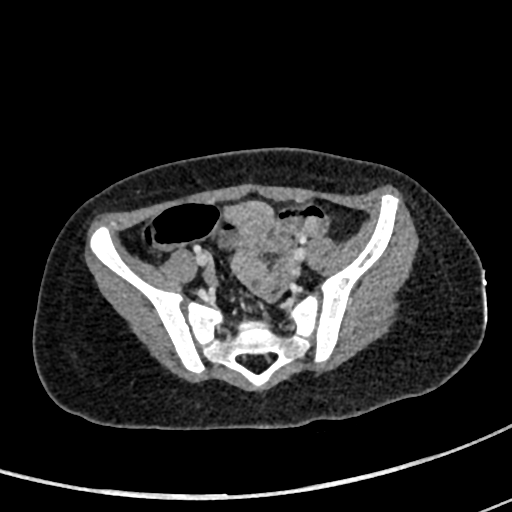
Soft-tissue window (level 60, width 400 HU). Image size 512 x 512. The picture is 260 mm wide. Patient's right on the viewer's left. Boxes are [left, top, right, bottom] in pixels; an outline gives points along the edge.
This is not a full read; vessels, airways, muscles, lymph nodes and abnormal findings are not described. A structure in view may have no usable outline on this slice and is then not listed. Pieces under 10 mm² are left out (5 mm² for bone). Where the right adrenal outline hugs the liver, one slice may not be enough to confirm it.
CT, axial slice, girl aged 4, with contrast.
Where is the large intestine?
Outline 192,202 214,204 220,209 222,218 210,234 203,239 170,250 154,249 146,245 143,237 144,229 155,215 170,206.
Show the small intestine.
Outline 245,200 261,201 273,210 310,202 327,214 325,236 299,236 293,249 298,265 290,272 296,281 289,282 286,291 274,303 254,293 235,274 231,267 235,251 232,248 221,250 212,240 224,218 223,207 with a hole 261,251 280,253 280,260 273,270 267,271 256,257.
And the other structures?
- Bones: outline 101,227 107,229 120,259 135,275 156,289 173,292 181,296 179,308 203,366 200,372 192,371 184,365 149,298 107,266 95,254 90,241 93,234; outline 192,302 214,309 218,311 221,315 221,320 213,326 213,338 204,344 200,343 196,338 192,325 188,318 188,306; outline 251,322 262,324 262,328 276,338 290,339 297,336 306,340 309,344 300,357 280,366 260,385 254,384 239,371 218,361 213,361 204,353 204,349 215,341 222,344 234,342 242,331 240,326 with a hole 268,351 275,352 278,357 260,374 255,374 235,361 235,357 240,353 265,353; outline 309,296 315,298 317,301 317,308 314,327 309,335 304,336 297,333 298,327 292,316 292,312 297,305; outline 387,194 398,200 390,238 381,255 351,287 337,339 330,354 326,359 316,361 317,329 324,297 322,286 329,278 352,263 364,250 378,222 382,196
- Skin surface: outline 262,147 305,148 385,165 415,180 445,208 471,242 485,275 485,332 471,358 444,384 424,395 357,417 289,429 121,429 91,423 59,406 38,376 32,335 44,267 68,219 103,189 142,170 186,158